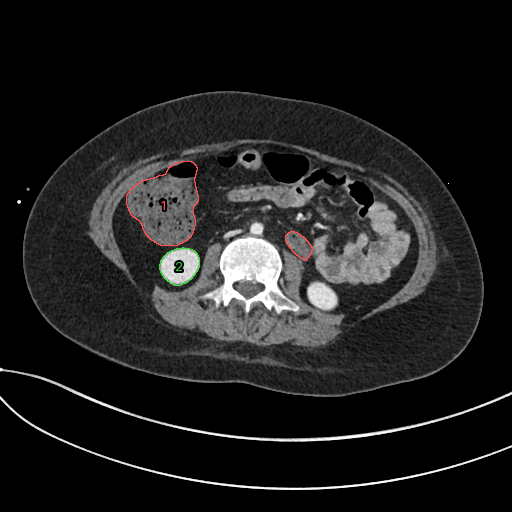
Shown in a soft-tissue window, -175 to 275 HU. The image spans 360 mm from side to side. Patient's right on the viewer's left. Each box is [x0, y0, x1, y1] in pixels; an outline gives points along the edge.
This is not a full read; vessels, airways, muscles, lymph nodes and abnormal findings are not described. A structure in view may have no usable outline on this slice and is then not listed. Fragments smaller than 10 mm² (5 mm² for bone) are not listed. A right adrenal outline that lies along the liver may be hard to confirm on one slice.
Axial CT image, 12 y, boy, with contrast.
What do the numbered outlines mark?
1: large intestine
2: right kidney
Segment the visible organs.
- Small intestine: outline 251,148 263,153 301,153 307,156 313,167 330,168 367,184 375,199 394,211 397,226 410,234 409,247 391,278 371,285 337,284 324,278 314,265 314,241 319,236 328,237 328,256 341,254 346,241 354,241 359,232 368,238 361,252 366,253 376,238 371,224 358,217 356,202 340,187 321,187 310,202 290,208 278,207 266,199 237,203 226,199 224,195 232,190 277,184 264,167 256,170 243,166 227,168 216,160 221,154; outline 317,205 323,206 329,211 336,213 337,217 335,221 332,222 323,217 316,209 315,207; 49.6 cm²
- Large intestine: outline 181,161 191,161 197,167 194,181 198,201 193,207 195,225 191,236 182,243 160,245 145,234 140,222 130,214 126,195 140,181 162,175 168,167; [285, 231, 312, 260]; 24.4 cm²
- Right kidney: [159, 247, 199, 285]; 5.9 cm²
- Left kidney: [306, 280, 339, 311]; 3.9 cm²
- Bones: outline 249,237 261,239 276,250 281,262 276,285 286,298 297,305 296,310 281,309 277,311 273,305 268,308 260,300 253,301 246,310 246,303 235,297 232,297 226,305 222,299 217,304 213,298 203,297 224,285 225,278 220,268 220,259 226,247 236,240 with a hole 237,279 260,281 266,287 262,292 246,300 231,286
- Skin surface: outline 226,90 337,108 395,137 435,172 467,224 483,278 483,299 477,325 466,346 451,362 422,379 344,397 298,395 247,383 191,382 135,371 72,343 45,319 26,283 22,248 32,205 48,179 86,142 131,114 176,98